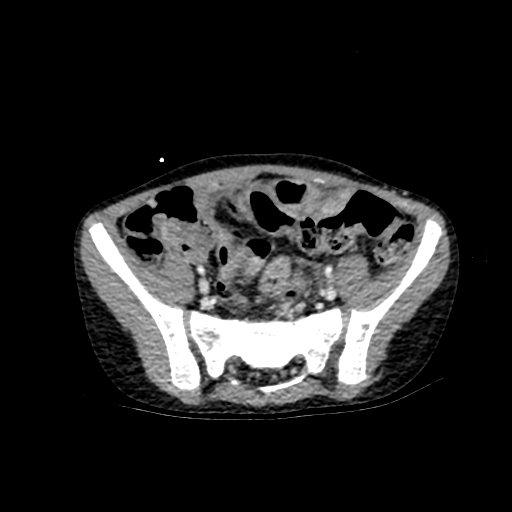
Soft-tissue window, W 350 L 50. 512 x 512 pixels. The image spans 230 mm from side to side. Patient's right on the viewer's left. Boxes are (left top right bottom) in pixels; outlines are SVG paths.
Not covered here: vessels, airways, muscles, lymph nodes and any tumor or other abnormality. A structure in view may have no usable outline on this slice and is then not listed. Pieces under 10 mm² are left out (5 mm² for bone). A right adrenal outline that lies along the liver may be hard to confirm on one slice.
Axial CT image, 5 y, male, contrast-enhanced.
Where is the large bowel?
Outline M179 184L187 185L194 191L197 206L215 231V240L207 253L182 241L169 243L164 248L159 262L148 265L140 261L130 249L124 236V218L129 211L158 191Z; outline M216 223L234 228L245 237L260 236L268 239L273 245L270 259L279 254H286L291 259V268L298 269L304 274L306 281L303 291L292 299H272L261 294L256 287L260 271L251 281H245L240 270L225 291H218L214 287L218 270Z; outline M249 187L262 189L287 212L316 217L333 214L353 190L364 188L401 211L414 226L413 239L404 254L386 264L376 262V242L365 235L356 236L352 244L338 254H310L285 234L270 235L230 214L221 201L222 197Z.
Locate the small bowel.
At (172 243 207 262); (272 178 316 206).
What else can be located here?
Bone: outline M98 223L104 228L132 274L155 301L168 309L181 312L188 349L198 369L199 382L194 388H180L173 383L166 345L157 324L141 300L104 259L92 239L89 230Z; outline M333 309L340 311L342 327L329 346L327 361L316 372L308 370L307 360L301 353L278 367L254 366L239 355H230L223 362L221 373L213 376L208 372L206 359L190 329L194 312L209 318L246 323H294Z; outline M300 376H303L300 381L286 387L268 392L261 389L268 386H276L279 384L290 382Z; outline M428 220L435 222L441 230L433 253L422 270L394 300L376 324L366 352L365 378L353 384L341 381L338 376L339 360L346 344L345 336L352 310H372L394 292L412 265Z
Body surface (skin): outline M253 153H299L341 162L381 183L430 200L449 219L459 254L453 304L429 360L404 387L373 401L339 407L273 414L185 413L153 407L129 397L104 371L86 330L76 284L74 239L83 217L97 204L191 162L214 156Z